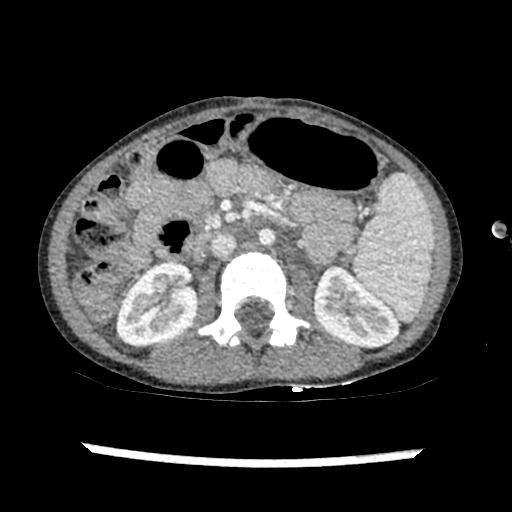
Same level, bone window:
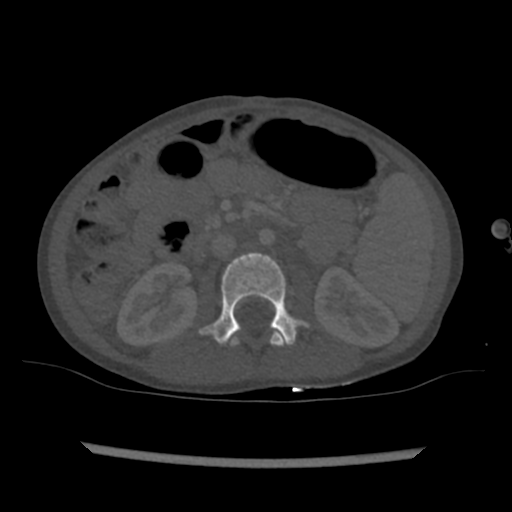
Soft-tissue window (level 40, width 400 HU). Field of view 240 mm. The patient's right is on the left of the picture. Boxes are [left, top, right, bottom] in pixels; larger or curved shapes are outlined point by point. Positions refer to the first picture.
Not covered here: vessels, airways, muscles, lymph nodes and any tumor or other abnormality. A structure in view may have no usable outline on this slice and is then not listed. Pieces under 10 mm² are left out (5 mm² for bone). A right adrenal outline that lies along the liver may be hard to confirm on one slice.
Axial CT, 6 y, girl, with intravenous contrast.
On this slice:
Spleen: outline 394,172 403,172 416,182 427,202 433,225 428,285 421,308 409,323 402,321 353,269 364,226 376,213 378,188
Stomach: outline 280,113 304,117 370,140 384,160 383,173 377,183 362,194 338,194 300,185 258,163 243,145 242,136 259,119
Duodenum: outline 214,231 219,231 220,234 206,244 203,263 201,265 196,265 192,261 192,248 196,236 199,233
Small bowel: outline 175,137 197,144 213,158 225,155 249,159 292,184 352,199 357,207 359,235 349,262 345,264 335,260 321,264 311,261 302,249 296,225 285,210 285,200 281,195 269,193 256,198 239,191 215,198 214,207 203,216 202,226 194,236 187,259 154,260 138,270 124,253 132,236 130,210 124,199 126,182 154,148
Large bowel: outline 110,170 122,178 122,200 128,211 130,236 122,253 139,275 123,295 111,330 102,333 92,324 71,290 72,275 92,262 75,244 72,228 83,198; outline 242,111 254,111 262,115 242,132 239,137 238,151 227,150 214,157 197,142 176,135 153,147 134,171 130,171 124,163 122,155 142,142 206,118 225,117
Right kidney: outline 163,262 183,264 191,273 193,279 186,285 194,289 197,300 193,323 182,333 152,345 130,345 121,339 116,330 120,307 136,281 150,268
Left kidney: outline 333,266 349,273 394,314 399,329 393,340 377,347 360,347 339,339 321,325 314,311 314,293 323,272
Bone: outline 249,252 265,254 278,265 285,279 284,302 287,312 306,323 296,329 295,339 291,344 271,343 273,331 270,323 274,309 267,299 256,295 243,298 234,310 239,324 239,329 235,333 235,344 220,343 210,334 200,332 203,327 213,323 221,313 221,283 226,267 235,258
Body surface (skin): outline 217,97 303,100 337,110 400,144 435,177 457,220 462,261 459,279 439,326 415,357 388,371 338,387 301,390 298,386 275,385 234,394 187,393 151,387 114,373 84,356 60,333 44,302 38,274 40,237 56,199 82,169 128,133 171,110